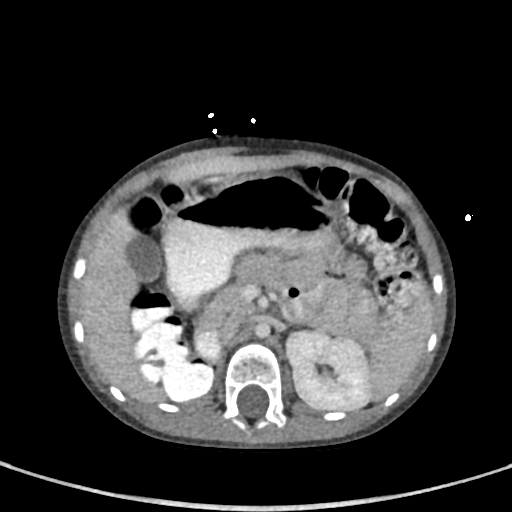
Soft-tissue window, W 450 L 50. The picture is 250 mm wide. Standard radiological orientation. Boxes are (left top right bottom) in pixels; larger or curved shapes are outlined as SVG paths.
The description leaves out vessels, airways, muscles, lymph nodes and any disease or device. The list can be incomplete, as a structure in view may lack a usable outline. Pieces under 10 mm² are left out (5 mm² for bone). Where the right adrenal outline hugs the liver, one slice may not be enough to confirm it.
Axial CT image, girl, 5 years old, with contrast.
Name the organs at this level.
Liver, gallbladder, large intestine, stomach, duodenum, pancreas, spinal canal, small intestine, left kidney and spleen.
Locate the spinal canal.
At (238 384 268 417).
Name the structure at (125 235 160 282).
Gallbladder.
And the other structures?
- Liver: outline M116 209L135 232L123 248L129 269L138 282L128 301L133 361L143 381L163 391L165 399L160 402L134 399L113 383L94 363L86 341L82 318L86 271L100 234Z; outline M280 155L300 156L307 159L308 162L295 166L220 173L180 183L170 180L167 176V172L174 168L209 158Z
- Large intestine: outline M167 183L176 184L184 188L188 195L186 201L172 208L152 231H145L134 226L126 215V210L131 200L142 192L156 189Z; outline M142 286L157 288L171 298L174 313L185 320L184 335L188 344L200 358L214 364V380L204 394L173 401L162 387L150 384L140 374L134 356L130 301Z; outline M324 164L356 173L373 183L400 212L411 232L417 268L425 279V287L416 295L403 318L389 331L380 329L378 302L366 285L367 260L344 244L337 229L338 219L333 206L302 180L301 171L305 166Z
- Stomach: outline M274 174L294 178L330 206L335 216L331 236L310 249L262 246L243 252L233 264V279L224 283L200 308L186 311L172 297L166 284L161 245L165 227L179 210L200 196L236 182Z
- Duodenum: (193 302 225 362)
- Pancreas: outline M254 251H259L263 255L259 274L254 281L245 282L239 285V301L229 315H224L214 306L212 301L216 294L225 285L230 284L235 280L234 267L238 260L245 254Z
- Small intestine: outline M334 234L348 252L362 258L367 265L363 285L376 301L378 329L382 334L367 347L347 335L331 334L297 321L278 290H265L256 285L269 249L308 252L325 245Z
- Left kidney: outline M307 329L324 332L331 338H349L363 349L369 368L371 397L368 403L347 411L319 410L311 407L297 393L292 365L286 355V342L290 333Z
- Spleen: outline M424 291L430 295L433 311L424 349L403 384L393 393L378 399L372 390L370 348L404 320L419 294Z
- Skeleton: (74 260 85 277); (74 324 83 340); (112 388 122 399); (161 404 175 411); outline M251 344H258L268 349L277 362L281 411L285 419L282 425H278L267 418L268 394L260 385L253 382L246 384L238 392L236 398L237 413L233 417H227L225 414L227 409L226 377L228 366L238 350Z; (326 412 343 419); (387 395 396 403); (428 336 435 348); (434 276 441 291)
- Outer skin contour: outline M238 133L322 142L383 166L412 190L445 242L455 281V321L445 358L428 387L408 409L383 428L361 439L278 448L206 447L158 440L109 412L85 386L68 357L58 323V282L70 240L86 213L120 177L155 154L192 140Z